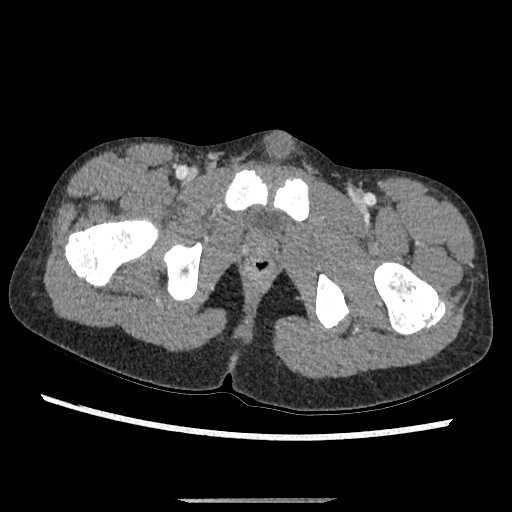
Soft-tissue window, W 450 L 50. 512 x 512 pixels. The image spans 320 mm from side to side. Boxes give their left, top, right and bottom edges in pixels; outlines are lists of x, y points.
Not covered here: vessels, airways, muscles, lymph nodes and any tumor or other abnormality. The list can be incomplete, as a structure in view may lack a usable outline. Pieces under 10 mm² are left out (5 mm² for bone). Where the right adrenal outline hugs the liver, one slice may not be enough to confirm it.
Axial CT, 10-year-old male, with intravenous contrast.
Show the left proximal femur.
Outline (384, 262) (393, 262) (404, 266) (435, 290) (444, 303) (444, 313) (436, 323) (410, 334) (400, 333) (391, 326) (388, 309) (373, 278) (375, 269); about 13.2 cm² on this slice.
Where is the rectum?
At left=242, top=256, right=275, bottom=289; about 3.5 cm² on this slice.
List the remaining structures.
Urinary bladder: left=246, top=204, right=285, bottom=235; about 3.9 cm² on this slice
Prostate: left=243, top=234, right=278, bottom=254; about 2.5 cm² on this slice
Right proximal femur: outline (136, 219) (149, 220) (157, 229) (157, 238) (148, 250) (119, 265) (105, 285) (94, 286) (76, 274) (65, 256) (66, 243) (71, 233) (100, 223); about 16.0 cm² on this slice
Other bones: left=164, top=243, right=202, bottom=300; left=225, top=170, right=268, bottom=210; left=273, top=178, right=309, bottom=221; left=315, top=274, right=349, bottom=328
Outer skin contour: outline (267, 130) (287, 132) (343, 166) (403, 170) (425, 176) (453, 191) (466, 204) (479, 226) (485, 247) (493, 321) (489, 347) (474, 365) (434, 387) (398, 401) (345, 411) (295, 411) (259, 403) (242, 395) (233, 388) (233, 377) (229, 373) (217, 388) (204, 391) (171, 389) (127, 377) (39, 337) (15, 315) (9, 299) (14, 268) (55, 184) (84, 153) (122, 138) (152, 136) (209, 145)